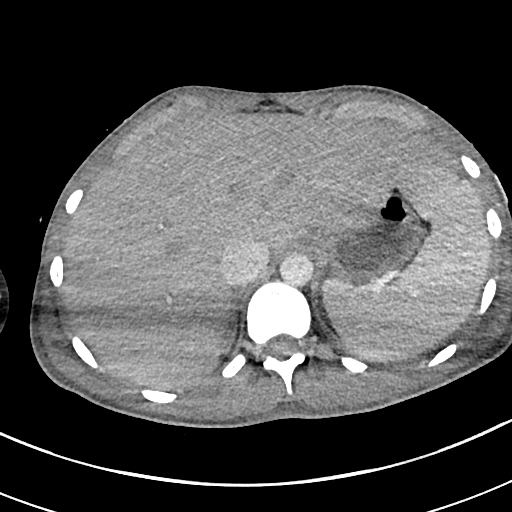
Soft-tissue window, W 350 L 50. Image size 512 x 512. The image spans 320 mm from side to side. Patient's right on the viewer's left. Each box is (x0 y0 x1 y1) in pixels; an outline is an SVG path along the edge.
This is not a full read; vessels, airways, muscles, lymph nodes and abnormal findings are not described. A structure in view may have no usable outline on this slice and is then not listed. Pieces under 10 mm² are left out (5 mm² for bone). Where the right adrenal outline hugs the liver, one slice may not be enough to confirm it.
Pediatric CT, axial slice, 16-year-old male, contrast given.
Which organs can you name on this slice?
Spinal canal, liver, spleen, stomach and right adrenal gland.
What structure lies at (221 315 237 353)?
Right adrenal gland.
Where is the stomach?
Outline M392 190L407 201L419 218L424 230L423 238L404 267L364 284L353 283L332 267L330 244L342 232L364 227L375 215L384 195Z; 21.0 cm².
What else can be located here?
- Spinal canal: outline M278 335L289 336L294 343L293 350L287 357H277L273 355L269 349V342Z
- Liver: outline M198 113L291 114L334 120L382 118L414 130L449 150L457 158L458 166L450 169L437 163L422 162L413 168L403 183L383 193L376 210L363 225L347 227L322 239L303 238L282 250L253 281L235 291L218 358L208 375L190 385L151 387L107 368L82 340L66 300V244L72 220L82 200L112 165L174 120Z; 232.2 cm²
- Spleen: outline M423 164L455 174L478 196L488 235L483 281L463 320L433 345L400 359H365L353 355L341 343L322 295V284L330 280L351 289L379 290L395 280L413 261L432 230L430 222L416 210L409 190L410 176Z; 65.8 cm²
- Bones: outline M56 256H59L62 261V280L61 283L57 286L54 284L50 276V267Z; (66 190 82 213); outline M75 337H77L88 349L97 365L96 367H93L84 361L77 353L72 343L73 338Z; outline M143 390L163 391L166 393L174 394L175 397L170 402H154L144 396L142 393Z; outline M240 354L244 358L243 365L232 376H224L222 374L224 368L236 356Z; outline M273 282L287 284L304 297L309 308V326L300 337L282 332L260 344L252 339L248 333V305L257 290L265 284Z; outline M295 353L302 354L304 356V359L293 369L290 382L291 392L289 393L283 378L275 370L266 369L263 364L268 356L275 358L278 361H285L288 360Z; outline M345 357L357 360L363 363L366 367L360 372H353L343 364L342 358Z; outline M452 344H454L456 347L454 352L449 357L439 363L431 366L429 365V363L439 352Z; (461 156 479 177); outline M491 279L495 282V291L493 297L485 310L480 312L484 288L488 281Z; outline M490 209H492L496 213L501 225L500 232L496 237L493 236L488 229L486 215Z
- Skin surface: (1 277 9 325); outline M349 84L380 86L417 100L470 142L498 178L510 199L511 212L510 349L457 381L378 411L325 419H279L224 430L161 425L115 413L62 388L45 373L32 348L30 310L46 223L72 175L108 134L155 96L181 86L293 92Z